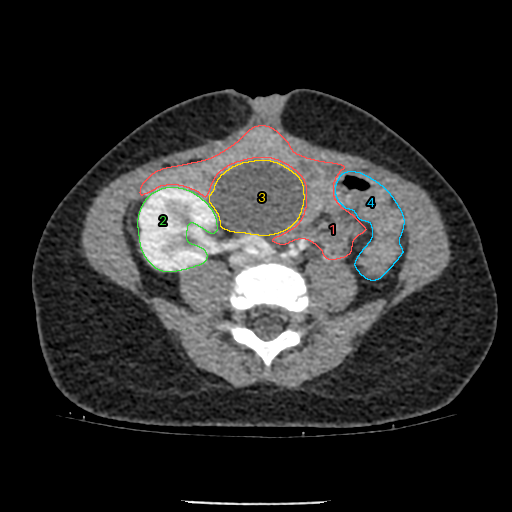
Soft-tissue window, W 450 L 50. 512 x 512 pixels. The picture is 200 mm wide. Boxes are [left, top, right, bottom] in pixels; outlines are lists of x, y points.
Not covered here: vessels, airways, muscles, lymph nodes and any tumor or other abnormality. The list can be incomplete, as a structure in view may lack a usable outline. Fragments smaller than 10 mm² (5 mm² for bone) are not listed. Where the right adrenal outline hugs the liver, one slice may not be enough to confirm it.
Pediatric CT, axial slice, female, younger than 2 years, with intravenous contrast.
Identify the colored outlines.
1: small bowel
2: right kidney
3: bladder
4: large bowel
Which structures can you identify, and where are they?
- Right kidney: outline 165,187 178,187 193,192 208,204 215,215 217,230 214,233 192,222 187,226 187,240 203,248 207,254 206,260 199,265 176,271 162,271 155,268 141,250 137,227 140,208 151,193; area 7.6 cm²
- Small bowel: outline 258,125 276,130 297,154 344,166 333,183 334,198 366,229 353,240 349,254 328,259 314,243 304,238 285,244 272,241 299,222 306,206 304,180 294,169 277,159 253,157 228,165 216,175 205,197 177,184 161,185 140,194 142,183 155,171 210,158; area 12.6 cm²
- Bladder: outline 254,160 270,160 283,165 295,173 303,185 304,199 299,217 290,227 278,233 258,235 224,229 209,202 209,195 221,174 232,166; area 8.8 cm²
- Large bowel: outline 347,171 360,172 382,185 393,197 403,215 404,224 399,238 403,252 393,265 375,280 365,278 354,265 357,256 372,236 371,225 359,219 353,210 345,208 335,194 339,176; area 6.7 cm²
- Bone: outline 268,264 281,266 299,276 307,299 307,304 303,309 292,311 271,303 258,303 244,309 238,309 232,304 231,297 240,277 252,268; outline 238,327 250,330 256,336 264,341 272,340 286,331 295,332 299,336 299,339 297,343 294,345 286,347 279,351 267,363 252,348 235,339 232,331 234,328
- Body surface (skin): outline 295,90 329,94 376,117 415,148 465,205 481,241 497,308 493,338 476,372 461,392 440,409 398,422 357,428 163,427 107,419 76,406 58,389 44,361 32,293 36,251 46,224 59,203 119,141 171,106 217,91 265,95